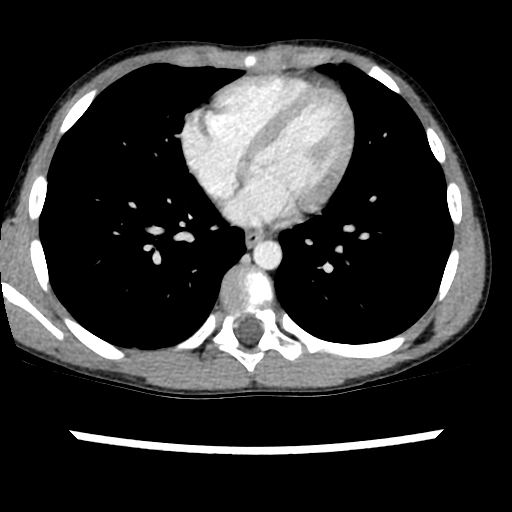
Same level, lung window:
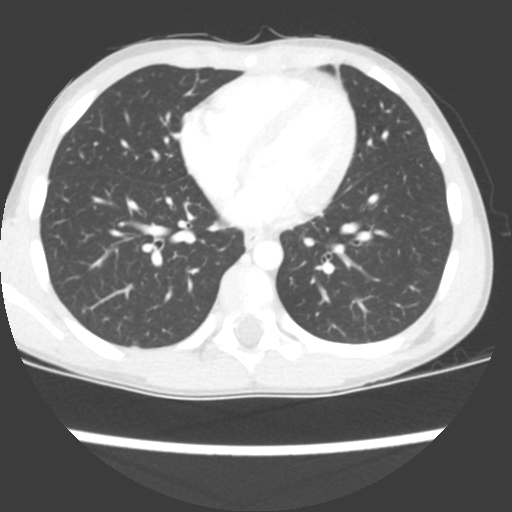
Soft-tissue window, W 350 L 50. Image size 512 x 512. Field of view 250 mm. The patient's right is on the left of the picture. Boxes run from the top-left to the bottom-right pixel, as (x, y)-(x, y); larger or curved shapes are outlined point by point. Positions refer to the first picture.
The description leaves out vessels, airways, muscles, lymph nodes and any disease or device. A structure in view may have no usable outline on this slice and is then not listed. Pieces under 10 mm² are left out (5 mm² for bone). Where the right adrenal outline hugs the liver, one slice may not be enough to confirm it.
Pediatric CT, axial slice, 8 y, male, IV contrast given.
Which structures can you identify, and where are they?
The right lung is at outline (152, 64) (240, 71) (234, 79) (187, 111) (181, 119) (180, 129) (172, 135) (179, 143) (187, 172) (219, 216) (208, 229) (211, 232) (225, 228) (240, 230) (245, 250) (221, 276) (217, 296) (207, 316) (192, 333) (176, 343) (161, 347) (128, 347) (111, 343) (87, 329) (60, 300) (50, 281) (40, 237) (40, 217) (50, 183) (50, 165) (64, 135) (109, 86) with a hole (186, 209) (194, 217) (188, 228) (196, 240) (191, 244) (173, 242) (171, 236) (180, 228) (177, 223) (187, 219) with a hole (152, 223) (168, 229) (157, 242) (138, 227) with a hole (152, 242) (161, 249) (160, 266) (155, 266) (151, 262) (151, 254) (141, 248) (143, 244); 91.3 cm². Heart at outline (250, 75) (287, 75) (317, 82) (342, 95) (351, 110) (354, 131) (346, 165) (325, 204) (312, 216) (294, 225) (264, 229) (244, 227) (229, 220) (193, 176) (184, 157) (182, 129) (186, 117) (206, 107) (212, 96) (223, 87); 49.1 cm². The spinal canal is at (238, 319)-(263, 343). Esophagus at (246, 231)-(264, 248). The left lung is at outline (342, 64) (356, 68) (396, 94) (419, 121) (429, 150) (443, 174) (445, 203) (453, 231) (437, 290) (427, 308) (402, 331) (365, 343) (343, 343) (313, 335) (289, 315) (276, 290) (276, 274) (284, 258) (280, 235) (324, 214) (354, 153) (356, 118) (340, 79) (338, 68) with a hole (352, 222) (358, 225) (358, 229) (353, 234) (343, 234) (341, 227) with a hole (360, 231) (369, 231) (372, 237) (361, 242) (355, 238) with a hole (336, 243) (344, 246) (351, 266) (348, 267) (331, 250) with a hole (326, 259) (334, 265) (330, 274) (315, 268); (321, 65)-(335, 75); 69.2 cm². Bones: outline (3, 283) (6, 283) (11, 286) (21, 294) (52, 325) (57, 328) (62, 333) (63, 336) (60, 339) (58, 338) (31, 313) (11, 302) (4, 295); (29, 177)-(46, 218); (30, 240)-(47, 289); outline (92, 91) (94, 92) (94, 94) (86, 109) (66, 130) (62, 131) (62, 123) (68, 112) (78, 100); outline (67, 319) (76, 323) (91, 334) (108, 343) (121, 352) (123, 355) (120, 358) (111, 359) (96, 353) (75, 336) (65, 322); outline (212, 315) (215, 319) (214, 326) (212, 330) (198, 345) (194, 347) (179, 347) (181, 344) (191, 338); outline (228, 316) (231, 316) (233, 318) (232, 331) (238, 342) (236, 349) (248, 354) (256, 354) (260, 352) (263, 354) (260, 360) (255, 364) (251, 371) (249, 371) (236, 357) (229, 352) (220, 349) (219, 347) (221, 345) (214, 341) (214, 338) (222, 329) (224, 320); outline (258, 272) (266, 278) (269, 284) (271, 297) (268, 300) (265, 299) (261, 303) (256, 304) (254, 308) (261, 311) (267, 309) (271, 310) (275, 316) (275, 325) (277, 329) (286, 337) (297, 342) (301, 346) (300, 354) (292, 360) (284, 357) (276, 349) (270, 348) (262, 350) (258, 345) (264, 333) (263, 322) (254, 312) (246, 310) (249, 305) (250, 297) (246, 285) (248, 280) (247, 275); outline (285, 314) (302, 330) (311, 336) (326, 342) (361, 345) (378, 343) (395, 338) (402, 338) (403, 340) (397, 348) (389, 353) (371, 358) (348, 357) (323, 349) (311, 352) (295, 334) (284, 328) (282, 320); (369, 66)-(398, 91); (427, 129)-(445, 161); outline (454, 250) (458, 253) (458, 263) (456, 271) (448, 290) (441, 299) (440, 285) (446, 264) (451, 253); (447, 184)-(462, 223). Skin surface: outline (301, 38) (344, 42) (385, 58) (420, 86) (445, 121) (475, 183) (489, 235) (490, 284) (485, 305) (474, 325) (450, 347) (413, 368) (352, 389) (312, 396) (158, 395) (87, 379) (23, 349) (14, 336) (1, 303) (1, 211) (35, 134) (59, 96) (100, 62) (140, 44) (203, 41) (250, 45).